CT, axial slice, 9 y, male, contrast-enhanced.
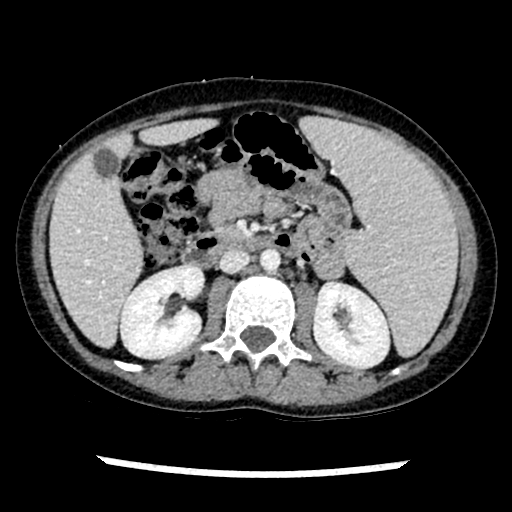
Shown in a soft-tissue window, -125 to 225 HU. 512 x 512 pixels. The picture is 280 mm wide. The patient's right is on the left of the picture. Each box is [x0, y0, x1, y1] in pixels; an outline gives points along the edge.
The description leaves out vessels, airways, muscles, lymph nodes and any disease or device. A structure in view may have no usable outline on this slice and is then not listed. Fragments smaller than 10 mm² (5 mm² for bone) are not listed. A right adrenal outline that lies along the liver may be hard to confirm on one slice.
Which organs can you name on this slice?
Spinal canal, liver, gallbladder, spleen, pancreas, duodenum, small intestine, large intestine, right kidney and left kidney.
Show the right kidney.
Outline 186,265 196,265 201,269 203,287 192,299 173,292 165,300 164,317 167,319 182,308 193,309 201,318 199,333 187,346 166,358 145,359 132,354 124,346 119,330 120,316 130,293 149,276.
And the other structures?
- Spinal canal: [240, 326, 275, 350]
- Liver: outline 88,154 100,179 117,181 120,202 133,224 142,252 141,266 120,307 115,336 109,347 90,340 70,314 60,295 49,254 50,222 56,199 70,172; outline 125,131 129,131 131,133 132,141 129,150 123,158 112,146 100,143 114,135; [139, 119, 218, 144]
- Gallbladder: [92, 146, 120, 179]
- Spleen: outline 306,116 348,122 394,139 432,172 451,202 458,236 452,288 433,332 422,348 412,355 404,356 398,351 384,307 344,257 346,233 359,229 363,220 335,164 318,153 301,129 300,121
- Pancreas: [218, 225, 243, 239]
- Duodenum: outline 214,231 234,241 243,241 254,236 268,235 279,231 287,232 292,239 286,251 275,246 267,246 258,251 248,251 233,247 227,248 208,269 204,269 198,264 186,263 182,260 184,251 196,238
- Small intestine: outline 253,109 271,110 294,124 323,165 324,179 349,202 352,215 342,237 345,268 340,279 319,278 302,260 287,254 294,240 292,231 312,211 308,204 292,206 280,218 253,214 214,226 205,222 196,179 216,164 218,153 230,136 234,118
- Large intestine: outline 138,147 160,150 181,166 200,203 201,232 184,244 175,263 153,270 142,268 144,251 135,224 139,207 128,197 120,178 132,150; outline 219,125 225,127 228,132 227,137 210,152 205,152 197,146 195,140 204,132
- Left kidney: outline 326,282 338,282 356,288 369,296 381,309 389,329 389,345 384,359 377,365 370,368 352,367 333,359 318,346 313,334 314,313 318,292
- Bones: [115, 361, 141, 371]; outline 254,276 275,279 289,290 294,310 289,339 295,347 308,354 310,359 293,357 285,365 275,354 269,353 259,360 256,367 256,362 250,354 262,352 276,340 273,331 261,323 248,324 239,334 249,352 236,349 229,359 225,360 215,349 201,349 224,332 227,304 233,290 242,281
- Skin surface: outline 223,77 318,81 377,98 425,130 465,175 487,213 495,239 495,300 480,344 468,361 440,386 390,411 342,419 305,420 249,409 206,413 172,411 135,403 103,389 65,363 41,338 24,304 15,253 22,204 40,169 72,135 109,110 158,88